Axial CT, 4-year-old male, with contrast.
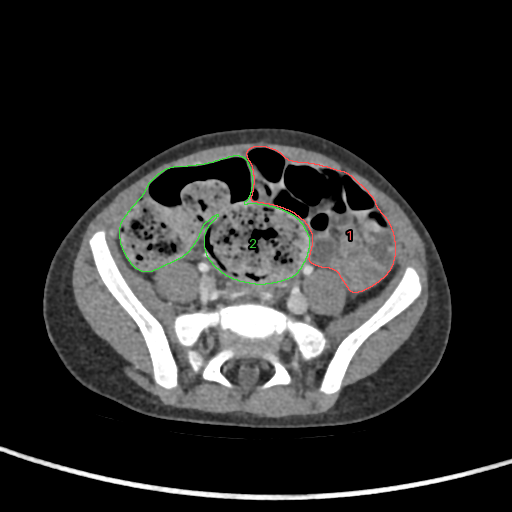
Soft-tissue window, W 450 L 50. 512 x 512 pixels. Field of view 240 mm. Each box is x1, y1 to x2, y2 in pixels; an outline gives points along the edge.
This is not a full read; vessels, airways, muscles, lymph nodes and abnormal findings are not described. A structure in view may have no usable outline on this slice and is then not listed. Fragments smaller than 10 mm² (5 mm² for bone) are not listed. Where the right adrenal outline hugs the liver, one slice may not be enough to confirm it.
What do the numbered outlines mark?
1: small intestine
2: large intestine
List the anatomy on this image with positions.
[{"structure": "large intestine", "location": ["outline [233, 155, 244, 157, 251, 170, 251, 192, 244, 203, 282, 209, 299, 219, 307, 231, 309, 248, 298, 272, 287, 279, 265, 284, 239, 281, 222, 273, 209, 260, 204, 248, 204, 233, 215, 215, 203, 225, 197, 240, 182, 257, 152, 271, 135, 268, 120, 244, 119, 227, 148, 183, 169, 167, 203, 164]"]},
{"structure": "small intestine", "location": ["outline [253, 146, 275, 149, 289, 160, 344, 171, 361, 184, 373, 197, 393, 231, 395, 256, 387, 274, 372, 286, 352, 292, 335, 270, 311, 263, 308, 258, 312, 234, 305, 222, 287, 209, 250, 198, 254, 176, 246, 152]"]},
{"structure": "bones", "location": ["outline [100, 231, 104, 233, 110, 255, 127, 286, 163, 330, 176, 367, 176, 384, 173, 387, 166, 388, 156, 381, 150, 352, 139, 326, 108, 289, 99, 274, 90, 240]", "outline [247, 304, 271, 308, 292, 322, 311, 326, 321, 333, 325, 341, 323, 348, 316, 355, 306, 358, 287, 327, 280, 333, 274, 331, 263, 338, 251, 338, 240, 335, 229, 328, 224, 329, 218, 322, 203, 328, 190, 345, 183, 344, 176, 334, 175, 321, 180, 316, 214, 313, 229, 306]", "x1=189 y1=352 x2=200 y2=369", "outline [228, 350, 231, 351, 232, 354, 220, 365, 219, 372, 227, 380, 229, 386, 224, 385, 218, 381, 204, 378, 203, 372, 209, 362, 220, 353]", "x1=264 y1=357 x2=290 y2=387", "outline [408, 268, 412, 268, 419, 278, 419, 294, 405, 308, 372, 332, 360, 344, 347, 365, 339, 388, 332, 393, 322, 391, 321, 387, 324, 377, 340, 344, 387, 301]"]},
{"structure": "skin surface", "location": ["outline [243, 129, 305, 132, 348, 150, 377, 171, 402, 196, 436, 248, 451, 305, 445, 349, 424, 383, 382, 415, 344, 426, 291, 430, 227, 428, 157, 419, 134, 412, 86, 388, 67, 370, 50, 341, 43, 306, 47, 274, 60, 244, 85, 211, 125, 176, 168, 149, 201, 135]"]}]